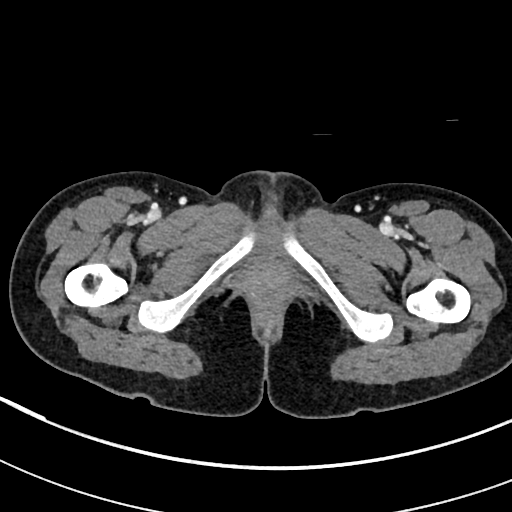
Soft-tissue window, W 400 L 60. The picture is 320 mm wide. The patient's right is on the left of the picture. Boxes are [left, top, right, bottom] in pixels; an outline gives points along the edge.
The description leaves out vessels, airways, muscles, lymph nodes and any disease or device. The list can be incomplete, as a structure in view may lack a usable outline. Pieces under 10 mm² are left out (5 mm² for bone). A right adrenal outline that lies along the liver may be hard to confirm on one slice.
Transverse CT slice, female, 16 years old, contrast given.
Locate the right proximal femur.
Outline 92,264 106,265 115,275 125,281 127,291 113,301 103,305 85,307 73,303 64,289 66,276 79,266.
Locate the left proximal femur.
Outline 437,278 459,284 468,292 470,300 469,310 463,319 457,322 432,321 420,317 407,309 406,300 408,296 423,290 432,280.
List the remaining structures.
- Other bones: outline 245,237 252,239 249,251 220,274 196,298 176,325 169,330 160,332 147,328 140,322 138,312 142,302 170,300 181,295 191,288 218,259; outline 290,239 295,240 320,265 339,292 351,304 365,312 389,314 392,320 392,327 388,335 375,341 360,338 349,325 329,294 288,251 285,244
- Skin surface: outline 132,170 160,174 208,191 244,172 272,170 296,174 331,199 390,182 428,184 470,198 511,235 510,367 480,383 437,399 392,411 362,412 334,419 296,417 266,402 234,417 181,413 115,395 55,369 26,344 12,318 8,280 16,248 38,211 61,190 96,176